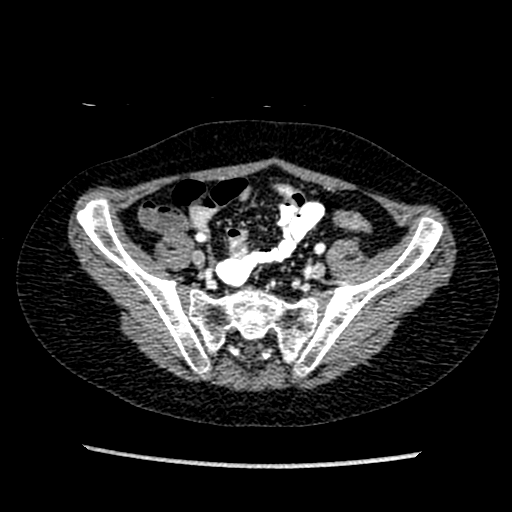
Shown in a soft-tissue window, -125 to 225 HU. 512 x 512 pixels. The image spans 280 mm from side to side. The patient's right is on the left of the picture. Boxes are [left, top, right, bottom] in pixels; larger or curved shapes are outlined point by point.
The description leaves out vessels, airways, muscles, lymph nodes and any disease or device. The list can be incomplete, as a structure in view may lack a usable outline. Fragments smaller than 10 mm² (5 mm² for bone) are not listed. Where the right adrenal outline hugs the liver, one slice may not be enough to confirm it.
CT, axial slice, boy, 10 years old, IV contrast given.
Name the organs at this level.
Small bowel and large bowel.
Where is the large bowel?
At [138, 200, 191, 232]; [333, 209, 371, 233].
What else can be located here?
Small bowel: outline 235,176 247,177 252,190 246,199 234,199 207,222 211,250 217,261 228,255 228,227 248,231 249,249 270,248 283,239 277,223 280,203 284,198 276,192 277,184 289,184 309,200 324,206 321,218 289,257 257,264 239,287 224,283 212,269 205,236 195,227 189,214 192,205 180,207 170,196 173,185 183,178 202,180 209,189 217,181
Bone: outline 95,199 105,200 117,239 136,264 150,275 175,282 174,287 182,311 209,361 209,366 203,371 194,369 180,352 179,346 141,286 92,241 80,223 77,218 78,212 90,200; [190, 290, 208, 315]; outline 190,317 201,317 200,321 202,323 202,326 211,336 208,342 210,344 218,344 223,336 222,343 219,346 216,345 215,350 209,350 200,327 190,319; outline 240,300 250,300 263,306 263,310 266,314 265,319 261,325 265,327 272,321 275,326 280,329 279,330 282,336 280,342 278,332 273,327 269,327 262,336 254,338 245,337 234,325 224,328 232,322 231,316 234,312 234,309 237,307 236,304; outline 422,218 430,218 442,227 438,240 423,262 401,280 374,294 350,320 310,373 301,373 294,368 298,361 295,358 286,360 283,350 293,351 291,345 304,334 306,339 297,351 301,356 323,319 335,289 342,285 362,284 385,271 405,251; [301, 298, 318, 336]
Body surface (skin): outline 234,119 310,122 347,130 381,146 440,182 469,207 493,251 499,277 499,296 487,331 460,364 421,393 358,417 307,427 220,427 134,407 74,375 45,350 22,313 16,289 16,268 26,234 46,203 71,178 91,166 129,154 192,126